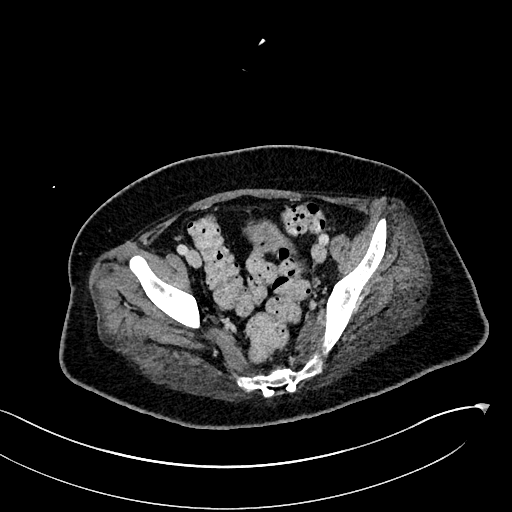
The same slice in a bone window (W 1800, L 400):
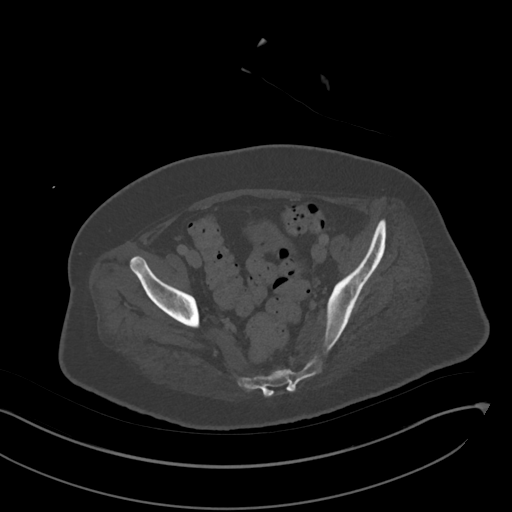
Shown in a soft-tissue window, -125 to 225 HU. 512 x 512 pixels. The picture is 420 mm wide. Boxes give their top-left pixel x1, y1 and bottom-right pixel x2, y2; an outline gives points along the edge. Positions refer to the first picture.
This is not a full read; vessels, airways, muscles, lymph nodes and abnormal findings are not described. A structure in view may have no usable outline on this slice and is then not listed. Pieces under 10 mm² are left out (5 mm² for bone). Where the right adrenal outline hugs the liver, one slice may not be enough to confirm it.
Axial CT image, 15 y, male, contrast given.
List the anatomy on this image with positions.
- Large intestine: outline [206, 212, 211, 213, 219, 224, 224, 243, 233, 251, 245, 281, 247, 272, 244, 265, 254, 242, 263, 241, 273, 248, 285, 246, 299, 252, 309, 263, 306, 276, 312, 292, 299, 303, 301, 321, 287, 324, 290, 335, 281, 351, 270, 354, 253, 346, 244, 332, 250, 317, 242, 318, 233, 309, 221, 311, 215, 303, 213, 293, 206, 286, 204, 261, 186, 228, 188, 221, 199, 219] with a hole [268, 290, 272, 294, 266, 300, 265, 308, 253, 314, 253, 308, 263, 301]; x1=280 y1=201 x2=329 y2=237; 69.1 cm²
- Urinary bladder: outline [260, 216, 268, 217, 275, 226, 295, 243, 297, 247, 296, 249, 294, 250, 287, 245, 272, 246, 263, 240, 248, 240, 244, 233, 243, 226, 248, 219]; 6.9 cm²
- Rectum: x1=248 y1=347 x2=269 y2=363; 1.8 cm²
- Bones: outline [136, 255, 142, 257, 153, 273, 163, 282, 188, 293, 195, 299, 199, 314, 199, 325, 197, 327, 187, 326, 175, 320, 148, 297, 137, 276, 130, 268, 130, 260]; outline [315, 356, 316, 361, 304, 372, 309, 373, 311, 371, 316, 371, 318, 369, 319, 370, 313, 375, 301, 379, 295, 385, 295, 389, 293, 391, 288, 391, 286, 389, 288, 385, 287, 383, 283, 385, 277, 385, 272, 388, 267, 385, 266, 387, 269, 390, 273, 390, 273, 393, 270, 396, 265, 396, 262, 390, 258, 387, 254, 389, 248, 389, 238, 383, 240, 378, 253, 378, 257, 376, 265, 377, 269, 376, 276, 370, 283, 369, 289, 369, 292, 372, 294, 372, 293, 374, 289, 375, 289, 378, 293, 382, 297, 377, 297, 374] with a hole [281, 377, 284, 377, 285, 380, 280, 384, 263, 383, 261, 385, 257, 385, 254, 383, 256, 379, 267, 379, 271, 381]; outline [381, 219, 385, 220, 386, 224, 385, 248, 382, 258, 361, 289, 348, 322, 337, 340, 327, 351, 324, 341, 328, 299, 334, 286, 363, 259, 376, 226]
- Skin surface: outline [272, 144, 343, 152, 386, 164, 415, 180, 435, 204, 471, 277, 487, 320, 487, 336, 483, 344, 465, 359, 378, 395, 315, 417, 260, 427, 186, 427, 120, 405, 70, 380, 62, 370, 59, 358, 60, 339, 70, 300, 68, 261, 74, 240, 87, 219, 118, 191, 163, 166, 195, 156]